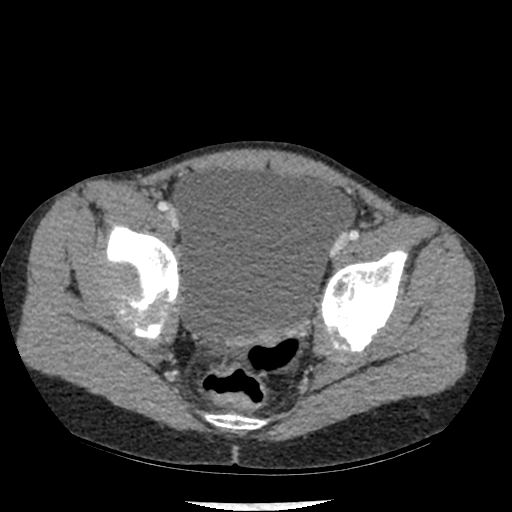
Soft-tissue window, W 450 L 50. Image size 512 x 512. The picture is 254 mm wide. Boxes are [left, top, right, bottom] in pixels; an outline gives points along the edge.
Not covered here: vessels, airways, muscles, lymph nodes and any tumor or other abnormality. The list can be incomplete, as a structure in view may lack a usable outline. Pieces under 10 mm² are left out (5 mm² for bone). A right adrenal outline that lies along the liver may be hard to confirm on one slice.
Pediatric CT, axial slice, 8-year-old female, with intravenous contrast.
Anatomy:
- Bladder: outline 213,168 261,169 311,178 339,189 355,206 353,222 337,235 329,250 315,303 304,325 264,335 224,338 198,335 182,322 181,232 173,189 184,175
- Rectum: outline 232,362 237,362 254,372 265,383 268,389 268,400 260,409 251,411 223,409 214,407 201,398 198,388 202,376 216,364
- Large bowel: [237, 329, 306, 374]
- Bone: outline 117,226 153,236 171,251 177,265 177,293 172,300 168,299 168,294 164,291 142,311 131,304 132,301 142,297 138,270 129,262 112,261 107,255 110,235; [135, 324, 160, 337]; [207, 415, 263, 429]; outline 394,251 403,252 405,260 393,308 370,341 361,350 354,351 339,332 329,328 324,321 322,302 326,288 341,269 352,264 377,261
- Body surface (skin): outline 235,141 285,142 325,154 399,199 439,218 479,253 499,293 501,323 489,358 474,387 439,431 378,457 328,467 265,470 178,465 127,455 92,443 68,428 46,401 24,363 1,300 1,257 23,223 43,202 84,179 147,166 197,148